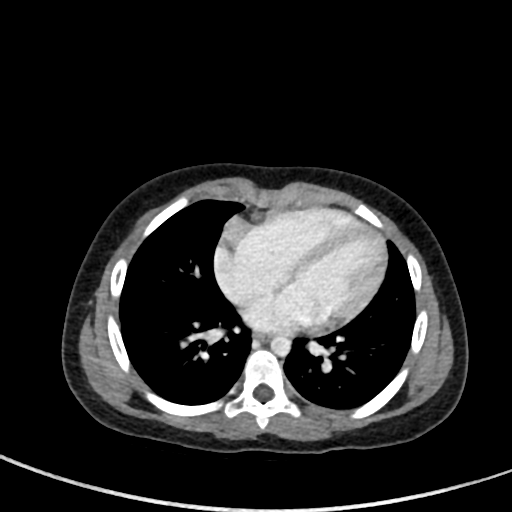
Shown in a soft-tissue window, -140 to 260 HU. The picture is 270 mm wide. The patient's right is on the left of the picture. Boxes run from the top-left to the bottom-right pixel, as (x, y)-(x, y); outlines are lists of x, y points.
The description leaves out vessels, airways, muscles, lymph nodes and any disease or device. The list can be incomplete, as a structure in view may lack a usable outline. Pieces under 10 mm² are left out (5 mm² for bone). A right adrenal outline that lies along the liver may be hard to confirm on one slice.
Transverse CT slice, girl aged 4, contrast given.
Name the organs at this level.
Right lung, heart, thymus, esophagus, spinal canal and left lung.
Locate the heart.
Outline (300, 207) (345, 211) (377, 230) (386, 246) (383, 278) (373, 296) (345, 324) (314, 337) (285, 336) (251, 327) (225, 296) (214, 273) (216, 249) (223, 232) (230, 225) (261, 212).
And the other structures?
Right lung: outline (204, 200) (234, 202) (242, 207) (224, 221) (211, 258) (213, 279) (239, 320) (232, 325) (219, 321) (213, 327) (203, 329) (202, 323) (194, 319) (187, 323) (190, 329) (174, 343) (178, 353) (194, 344) (195, 352) (181, 366) (200, 360) (203, 363) (202, 379) (215, 344) (222, 341) (227, 344) (232, 334) (239, 336) (247, 330) (249, 350) (237, 378) (221, 396) (204, 403) (179, 403) (155, 391) (134, 366) (122, 334) (120, 300) (128, 269) (144, 241) (169, 218) with a hole (190, 258) (200, 265) (203, 274) (200, 280) (177, 270) (178, 265) (191, 270) (193, 265) (187, 262)
Thymus: (224, 215)-(238, 227)
Esophagus: (252, 331)-(270, 345)
Spinal canal: (254, 385)-(273, 401)
Left lung: outline (389, 244) (398, 250) (405, 262) (415, 306) (409, 347) (399, 369) (380, 391) (353, 407) (330, 407) (307, 399) (284, 371) (295, 340) (304, 340) (304, 349) (321, 359) (319, 370) (323, 374) (328, 374) (337, 360) (347, 358) (345, 351) (338, 352) (338, 345) (345, 340) (343, 335) (337, 334) (334, 344) (328, 346) (319, 339) (346, 326) (373, 300) (386, 277)
Skeleton: outline (110, 317) (115, 322) (118, 328) (127, 355) (128, 367) (126, 371) (120, 366) (110, 344) (110, 339) (108, 335) (108, 320); (110, 260)-(126, 296); outline (182, 198) (186, 200) (186, 203) (181, 208) (158, 224) (149, 233) (146, 235) (144, 234) (146, 228) (158, 214); outline (148, 394) (152, 394) (168, 402) (183, 406) (202, 406) (212, 403) (221, 404) (216, 409) (205, 413) (191, 416) (182, 416) (168, 413) (159, 408) (148, 398); outline (258, 350) (264, 350) (274, 356) (281, 371) (282, 387) (286, 398) (299, 412) (299, 415) (295, 416) (286, 411) (279, 411) (267, 418) (267, 423) (263, 428) (258, 424) (257, 416) (248, 411) (240, 411) (231, 417) (225, 412) (227, 403) (238, 398) (244, 390) (245, 370) (248, 360) with a hole (262, 381) (268, 384) (275, 393) (274, 398) (263, 405) (254, 399) (251, 393); outline (404, 370) (406, 370) (407, 372) (403, 382) (397, 391) (381, 407) (366, 416) (359, 418) (353, 417) (357, 410) (373, 399); (355, 205)-(381, 226); (407, 256)-(421, 289); (412, 311)-(427, 352)
Outer skin contour: outline (208, 163) (314, 166) (341, 170) (381, 184) (417, 211) (443, 251) (457, 288) (467, 332) (468, 365) (464, 387) (457, 404) (443, 421) (417, 439) (397, 447) (283, 455) (213, 453) (139, 439) (113, 431) (89, 414) (66, 381) (61, 356) (66, 309) (84, 256) (107, 216) (133, 190) (166, 172)